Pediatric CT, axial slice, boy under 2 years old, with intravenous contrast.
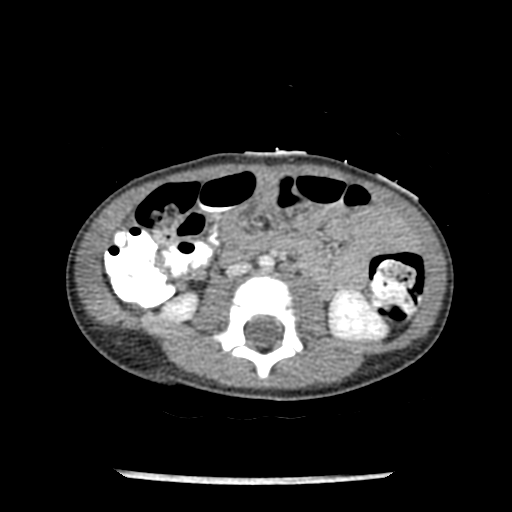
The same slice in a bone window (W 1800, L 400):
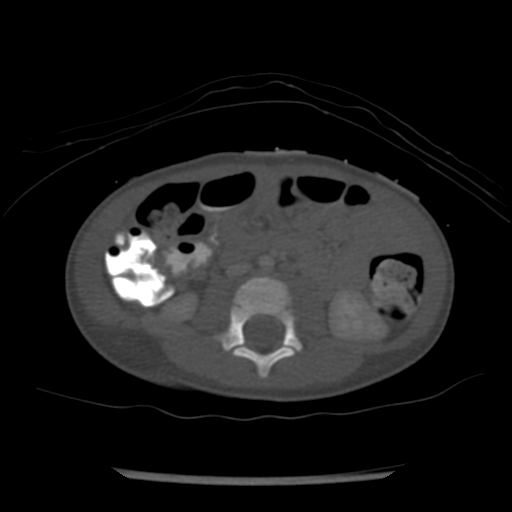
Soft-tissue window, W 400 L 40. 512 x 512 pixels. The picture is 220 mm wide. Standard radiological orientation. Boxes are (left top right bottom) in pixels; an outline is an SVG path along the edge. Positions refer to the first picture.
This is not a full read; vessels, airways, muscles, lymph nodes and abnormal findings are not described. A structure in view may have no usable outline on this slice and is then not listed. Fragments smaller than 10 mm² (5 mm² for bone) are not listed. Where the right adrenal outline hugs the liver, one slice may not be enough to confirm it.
Structures:
| Label | Position |
|---|---|
| Large bowel | outline M123 222L137 224L154 239L158 250L153 261L166 274L165 282H172L176 287V292L158 307L145 309L136 302H123L110 287L111 277L104 267L103 251L113 237L114 228Z; outline M404 251H416L423 255L426 281L419 310L403 328L397 330L370 303L367 265L369 259L376 254Z; area 14.8 cm² |
| Small bowel | outline M243 169L320 173L362 183L393 210L426 252L410 249L373 253L365 265L366 290L340 286L327 299L300 270L296 254L281 250L262 251L224 263L213 268L201 280L189 279L185 288L179 289L172 277L156 263L160 245L147 229L130 218L132 208L150 188L166 180H205Z; area 43.3 cm² |
| Right kidney | (162 292 197 322); area 1.5 cm² |
| Left kidney | (329 288 388 341); area 4.3 cm² |
| Bone | outline M264 276L278 280L286 286L294 311L295 334L302 347L292 356L275 362L269 368L267 375L261 377L251 360L233 355L232 348L226 351L215 336L228 329L230 309L234 304L237 290L248 281Z with a hole M258 313L274 315L285 326L282 345L266 355L259 354L244 345L242 327L248 319Z |
| Body surface (skin) | outline M272 150L304 152L382 176L405 188L421 203L444 238L452 266L448 314L432 345L408 366L374 383L338 395L300 401L248 399L189 389L134 375L105 358L76 323L66 289L70 250L88 217L116 190L142 176L206 156Z |